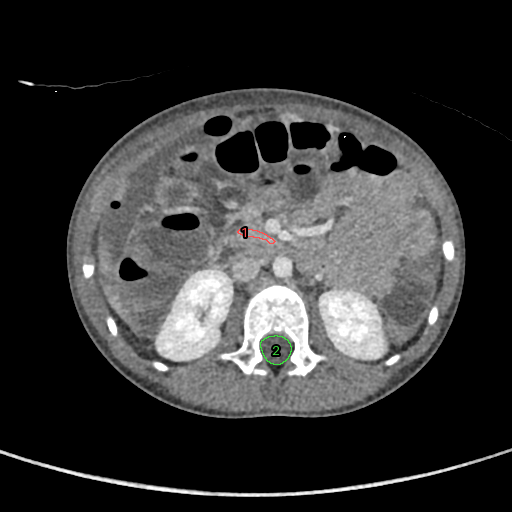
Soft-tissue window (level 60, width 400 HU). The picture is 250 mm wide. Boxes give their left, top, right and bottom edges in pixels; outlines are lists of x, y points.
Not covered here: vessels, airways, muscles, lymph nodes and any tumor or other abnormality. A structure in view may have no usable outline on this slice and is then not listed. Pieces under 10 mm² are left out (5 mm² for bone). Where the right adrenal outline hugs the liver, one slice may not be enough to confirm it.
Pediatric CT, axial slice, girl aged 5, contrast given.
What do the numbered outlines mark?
1: pancreas
2: spinal canal
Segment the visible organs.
Spinal canal: left=260, top=335, right=291, bottom=364
Liver: left=100, top=241, right=112, bottom=276; left=105, top=285, right=130, bottom=321; left=112, top=181, right=127, bottom=199
Gallbladder: left=155, top=177, right=196, bottom=207
Pancreas: left=237, top=228, right=275, bottom=243
Duodenum: outline (224, 234) (234, 234) (242, 238) (260, 240) (270, 245) (284, 244) (293, 248) (296, 251) (296, 256) (295, 259) (288, 256) (277, 256) (271, 259) (242, 256) (225, 269) (214, 269) (211, 266) (211, 258) (214, 253) (215, 243) (216, 240)
Small intestine: outline (332, 139) (336, 157) (327, 166) (331, 174) (339, 176) (355, 169) (383, 179) (402, 170) (414, 177) (431, 206) (439, 229) (441, 265) (435, 290) (420, 324) (404, 326) (387, 318) (367, 294) (349, 288) (327, 287) (322, 272) (311, 277) (298, 269) (298, 253) (317, 250) (327, 243) (328, 233) (353, 205) (355, 196) (352, 193) (345, 191) (336, 199) (334, 212) (328, 220) (302, 226) (287, 225) (275, 215) (260, 211) (244, 195) (242, 182) (273, 164) (287, 162) (296, 152) (322, 152)
Large intestine: outline (184, 212) (199, 214) (210, 226) (208, 262) (184, 279) (154, 336) (140, 337) (131, 326) (132, 318) (117, 290) (114, 281) (116, 265) (138, 220) (152, 214); left=172, top=150, right=200, bottom=178; outline (269, 119) (318, 121) (329, 130) (329, 141) (321, 150) (296, 150) (288, 159) (270, 163) (250, 176) (230, 176) (217, 167) (213, 149) (220, 140); left=329, top=130, right=398, bottom=176; left=385, top=320, right=416, bottom=345
Right kidney: outline (206, 269) (226, 273) (233, 285) (229, 309) (219, 326) (220, 338) (211, 350) (195, 359) (175, 361) (163, 357) (156, 350) (155, 340) (166, 316) (188, 278)
Left kidney: outline (328, 290) (354, 291) (375, 304) (382, 319) (388, 344) (388, 350) (382, 357) (373, 360) (356, 359) (333, 345) (318, 310) (318, 298) (321, 293)
Bones: left=84, top=265, right=93, bottom=276; left=108, top=320, right=116, bottom=333; outline (271, 286) (290, 289) (303, 303) (307, 317) (307, 342) (309, 348) (320, 358) (303, 375) (292, 372) (295, 368) (291, 359) (294, 342) (282, 330) (271, 329) (259, 340) (261, 359) (255, 368) (261, 370) (263, 372) (261, 374) (246, 373) (233, 360) (224, 357) (226, 354) (236, 352) (242, 346) (244, 319) (250, 301) (262, 290); left=429, top=309, right=437, bottom=322; left=444, top=242, right=453, bottom=258
Skin surface: outline (243, 88) (284, 88) (316, 93) (353, 104) (382, 118) (425, 151) (456, 200) (464, 232) (465, 269) (459, 303) (451, 324) (434, 354) (415, 375) (385, 397) (354, 411) (321, 417) (243, 418) (212, 417) (185, 411) (148, 394) (115, 369) (88, 335) (76, 310) (67, 272) (68, 227) (78, 195) (99, 160) (125, 133) (150, 116) (186, 100)